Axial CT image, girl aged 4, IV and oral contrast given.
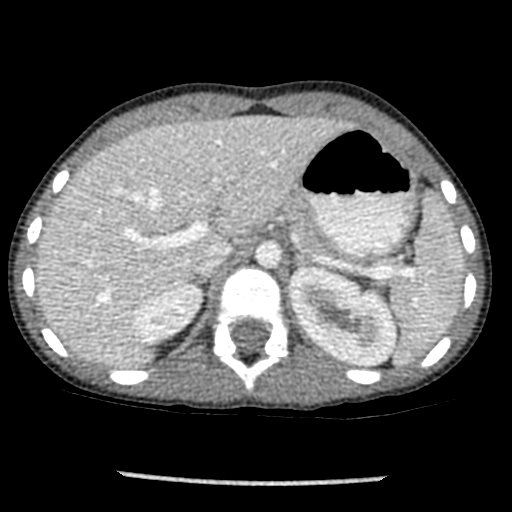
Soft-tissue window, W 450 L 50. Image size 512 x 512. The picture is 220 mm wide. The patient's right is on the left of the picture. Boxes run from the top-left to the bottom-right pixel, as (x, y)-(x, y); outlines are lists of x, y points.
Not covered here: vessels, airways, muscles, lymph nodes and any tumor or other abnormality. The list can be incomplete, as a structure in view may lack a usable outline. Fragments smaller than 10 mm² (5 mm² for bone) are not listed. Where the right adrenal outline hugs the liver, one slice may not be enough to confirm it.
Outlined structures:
[{"structure": "vertebral canal", "location": ["outline (247, 322) (260, 323) (265, 328) (266, 332) (265, 338) (260, 348) (252, 352) (246, 352) (239, 348) (234, 339) (234, 335) (238, 327) (241, 324)"]},
{"structure": "liver", "location": ["outline (252, 116) (319, 118) (343, 120) (350, 124) (330, 136) (316, 150) (274, 212) (249, 239) (202, 278) (170, 285) (138, 309) (134, 320) (135, 332) (141, 341) (156, 348) (149, 365) (103, 368) (76, 357) (49, 324) (40, 303) (36, 281) (36, 256) (44, 224) (72, 177) (98, 153) (142, 130)"]},
{"structure": "spleen", "location": ["outline (427, 188) (435, 190) (442, 199) (459, 237) (463, 260) (461, 294) (456, 311) (441, 336) (415, 361) (395, 365) (399, 329) (384, 289) (414, 259) (415, 242) (422, 221) (420, 205)"]},
{"structure": "stomach", "location": ["outline (355, 127) (374, 131) (407, 163) (415, 178) (418, 196) (415, 221) (408, 237) (389, 253) (369, 259) (349, 259) (336, 253) (312, 222) (302, 193) (303, 167) (336, 134)"]},
{"structure": "right kidney", "location": ["outline (179, 284) (191, 284) (201, 290) (201, 301) (194, 316) (182, 330) (167, 339) (157, 342) (143, 339) (136, 329) (136, 319) (139, 311) (154, 298)"]},
{"structure": "left kidney", "location": ["outline (307, 266) (323, 268) (355, 280) (380, 297) (395, 329) (395, 344) (387, 356) (368, 364) (347, 363) (323, 349) (307, 334) (294, 311) (289, 291) (293, 273)"]},
{"structure": "bone", "location": ["(22, 268)-(34, 296)", "(27, 217)-(41, 242)", "(42, 328)-(67, 356)", "(52, 170)-(68, 192)", "(112, 371)-(145, 383)", "outline (242, 268) (262, 272) (277, 285) (280, 291) (277, 314) (286, 329) (287, 353) (259, 373) (250, 388) (215, 351) (216, 326) (221, 323) (219, 316) (224, 312) (220, 298) (224, 284) with a hole (240, 314) (262, 317) (273, 325) (264, 348) (269, 357) (260, 360) (251, 368) (247, 368) (231, 355) (235, 351) (235, 346) (229, 336) (227, 325) (235, 315)", "(349, 371)-(377, 382)", "(422, 338)-(450, 366)", "(441, 180)-(456, 203)", "(460, 226)-(475, 252)", "(464, 274)-(476, 307)"]},
{"structure": "body surface (skin)", "location": ["outline (300, 80) (345, 82) (386, 100) (431, 142) (469, 194) (489, 247) (491, 293) (483, 326) (461, 360) (438, 379) (409, 393) (307, 411) (198, 409) (133, 403) (82, 390) (48, 369) (18, 329) (10, 306) (7, 270) (18, 219) (34, 189) (60, 154) (105, 112) (153, 90) (196, 82) (261, 86)"]}]